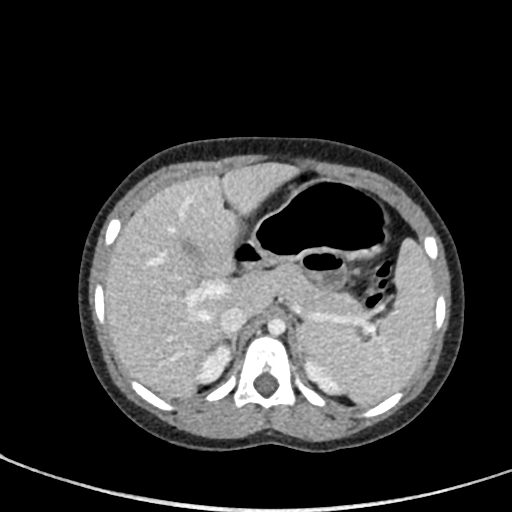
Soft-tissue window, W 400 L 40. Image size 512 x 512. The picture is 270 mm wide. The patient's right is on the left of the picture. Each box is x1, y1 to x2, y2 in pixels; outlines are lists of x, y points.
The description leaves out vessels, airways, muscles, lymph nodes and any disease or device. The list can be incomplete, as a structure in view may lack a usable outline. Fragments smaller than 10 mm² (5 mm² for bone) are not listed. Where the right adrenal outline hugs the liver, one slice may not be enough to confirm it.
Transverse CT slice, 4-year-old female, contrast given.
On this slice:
Liver: outline [263, 162, 288, 164, 300, 171, 279, 184, 253, 210, 232, 254, 235, 267, 232, 277, 238, 279, 252, 271, 265, 270, 273, 278, 273, 297, 250, 318, 236, 306, 223, 311, 218, 318, 218, 327, 224, 336, 196, 365, 192, 374, 195, 393, 177, 400, 164, 397, 126, 370, 108, 329, 106, 283, 116, 241, 134, 213, 148, 199, 169, 186, 201, 176, 221, 176, 234, 169] with a hole [183, 237, 191, 238, 203, 248, 199, 258, 191, 258, 180, 250, 178, 244]. Gallbladder at x1=180 y1=239 x2=201 y2=256. Right kidney: x1=195 y1=344 x2=231 y2=384. The right adrenal is at x1=232 y1=335 x2=236 y2=353. Duodenum: x1=234 y1=242 x2=269 y2=268. Stomach: outline [319, 181, 353, 185, 383, 208, 387, 229, 384, 247, 377, 254, 364, 258, 316, 250, 293, 260, 271, 262, 253, 243, 255, 227, 297, 190]. Vertebral canal at x1=254 y1=374 x2=276 y2=396. Pancreas: outline [288, 264, 299, 266, 306, 278, 319, 289, 329, 293, 342, 293, 351, 297, 363, 308, 363, 313, 359, 315, 348, 315, 311, 312, 295, 301, 278, 295, 274, 271, 279, 266]; x1=301 y1=323 x2=360 y2=358. The left adrenal is at x1=296 y1=323 x2=302 y2=364. Large bowel at x1=299 y1=172 x2=312 y2=183; outline [384, 259, 388, 260, 391, 264, 391, 272, 385, 295, 383, 301, 377, 308, 369, 309, 363, 304, 362, 299, 370, 287, 376, 266]; x1=386 y1=216 x2=393 y2=225. Small bowel: x1=301 y1=252 x2=347 y2=291. Left kidney: outline [309, 358, 314, 359, 327, 371, 340, 387, 340, 393, 333, 395, 329, 394, 325, 392, 317, 382, 308, 377, 305, 370, 305, 362]. Spleen at outline [407, 236, 420, 246, 431, 272, 435, 300, 431, 343, 420, 368, 403, 387, 375, 404, 360, 405, 321, 361, 357, 350, 376, 337, 380, 326, 392, 314, 398, 294, 396, 267]. Bone: x1=95 y1=286 x2=104 y2=320; x1=106 y1=220 x2=120 y2=243; outline [133, 382, 136, 382, 143, 386, 169, 405, 171, 408, 163, 409, 150, 403, 134, 389, 132, 385]; x1=207 y1=376 x2=235 y2=400; outline [263, 337, 278, 341, 285, 351, 289, 365, 289, 383, 293, 402, 291, 404, 279, 403, 265, 407, 260, 403, 249, 401, 238, 406, 235, 401, 235, 394, 238, 390, 246, 354, 250, 345, 255, 340] with a hole [263, 371, 269, 371, 279, 382, 278, 389, 267, 399, 263, 398, 252, 385, 254, 378]; x1=296 y1=379 x2=324 y2=405; x1=365 y1=393 x2=401 y2=416; x1=424 y1=237 x2=437 y2=258; x1=436 y1=297 x2=445 y2=326. Body surface (skin): outline [238, 136, 320, 138, 378, 154, 399, 166, 416, 182, 447, 227, 457, 250, 463, 279, 464, 313, 459, 349, 449, 374, 432, 400, 397, 431, 370, 443, 327, 452, 308, 452, 277, 445, 233, 451, 188, 449, 170, 444, 137, 425, 115, 404, 97, 378, 86, 352, 78, 307, 82, 253, 96, 215, 126, 176, 154, 154, 186, 142].